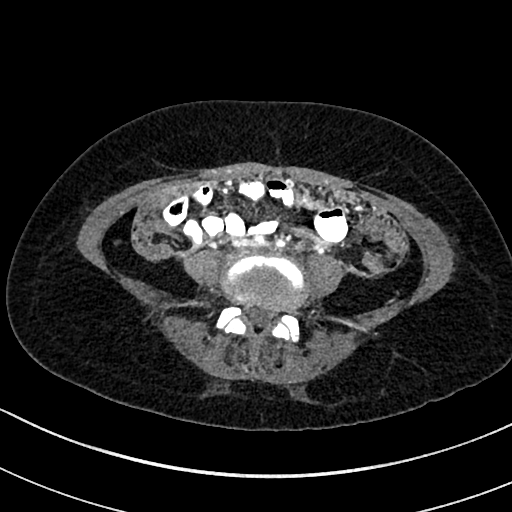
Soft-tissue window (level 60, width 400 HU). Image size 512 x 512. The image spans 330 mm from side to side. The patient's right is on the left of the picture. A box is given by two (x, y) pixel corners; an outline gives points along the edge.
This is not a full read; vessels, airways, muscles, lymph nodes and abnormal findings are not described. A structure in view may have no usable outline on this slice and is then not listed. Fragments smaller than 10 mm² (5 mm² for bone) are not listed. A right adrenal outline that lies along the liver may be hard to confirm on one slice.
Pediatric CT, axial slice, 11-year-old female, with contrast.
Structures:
[{"structure": "large bowel", "location": ["outline (150, 221) (159, 222) (165, 228) (165, 230) (160, 233) (155, 233) (152, 238) (147, 241) (142, 235) (142, 226)", "outline (367, 252) (373, 256) (378, 257) (382, 265) (380, 268) (371, 270) (364, 265) (362, 259)"]},
{"structure": "small bowel", "location": ["outline (270, 177) (282, 180) (328, 207) (341, 206) (348, 225) (345, 237) (334, 245) (322, 247) (282, 229) (269, 235) (245, 237) (223, 232) (210, 237) (205, 232) (202, 242) (197, 244) (183, 232) (183, 222) (171, 226) (163, 219) (163, 209) (174, 198) (208, 184) (213, 190) (210, 203) (203, 206) (190, 199) (189, 219) (200, 220) (208, 215) (223, 218) (234, 212) (244, 221) (247, 229) (250, 225) (275, 220) (313, 230) (316, 209) (293, 204) (286, 207) (279, 199) (266, 193) (255, 202) (238, 192) (240, 182) (264, 182)"]},
{"structure": "bone", "location": ["outline (230, 307) (239, 308) (240, 313) (235, 317) (238, 318) (245, 326) (243, 333) (227, 332) (223, 327) (217, 326) (222, 311)", "outline (250, 256) (263, 256) (267, 258) (276, 257) (288, 260) (301, 273) (301, 287) (294, 287) (291, 281) (275, 267) (264, 264) (260, 266) (254, 265) (249, 270) (237, 274) (231, 280) (228, 276) (228, 273) (232, 266) (241, 259)", "outline (285, 315) (292, 316) (297, 320) (298, 333) (297, 339) (295, 341) (290, 336) (288, 339) (286, 339) (283, 337) (277, 337) (272, 333) (273, 329) (279, 323) (283, 322) (281, 318)"]},
{"structure": "body surface (skin)", "location": ["outline (202, 100) (317, 102) (353, 108) (393, 120) (438, 148) (475, 188) (510, 246) (510, 364) (447, 399) (399, 417) (343, 429) (295, 432) (246, 432) (169, 419) (108, 401) (41, 367) (18, 341) (6, 305) (10, 263) (30, 216) (64, 171) (103, 136) (154, 110)"]}]